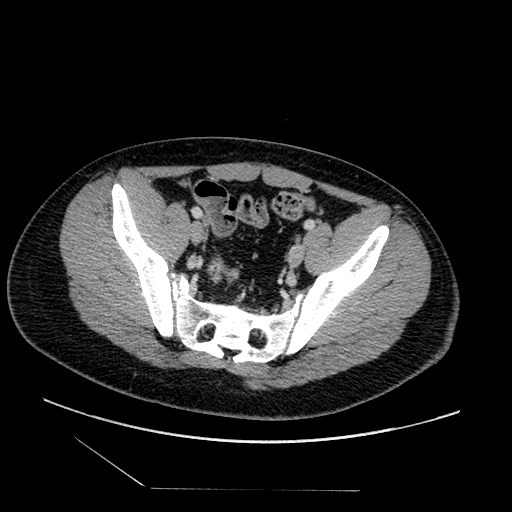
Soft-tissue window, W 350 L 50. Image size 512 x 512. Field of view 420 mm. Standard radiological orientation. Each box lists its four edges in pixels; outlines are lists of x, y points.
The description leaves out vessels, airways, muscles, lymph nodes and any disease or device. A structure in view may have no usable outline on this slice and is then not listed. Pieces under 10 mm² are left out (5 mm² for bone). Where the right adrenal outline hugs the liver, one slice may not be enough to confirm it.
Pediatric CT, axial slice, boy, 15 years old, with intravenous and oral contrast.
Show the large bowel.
Outline (215, 253) (220, 254) (229, 266) (238, 269) (238, 276) (233, 284) (227, 285) (221, 280) (214, 284) (207, 278) (205, 273) (206, 266) (211, 257); outline (291, 190) (303, 195) (311, 195) (315, 199) (315, 208) (312, 211) (307, 210) (301, 212) (297, 219) (295, 220) (286, 219) (275, 214) (271, 207) (271, 202) (277, 193); area 11.6 cm².
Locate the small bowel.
Outline (204, 179) (224, 184) (230, 193) (238, 199) (242, 194) (248, 194) (255, 200) (264, 198) (267, 202) (268, 224) (263, 228) (255, 228) (238, 218) (237, 225) (233, 231) (224, 236) (217, 236) (206, 212) (195, 200) (192, 193) (193, 185); area 17.7 cm².
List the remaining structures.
Bone: outline (115, 184) (126, 194) (140, 236) (164, 259) (171, 290) (172, 282) (178, 288) (183, 276) (189, 285) (187, 292) (194, 300) (233, 306) (257, 316) (271, 316) (290, 310) (297, 296) (301, 295) (297, 315) (279, 354) (264, 362) (235, 362) (233, 358) (241, 352) (240, 349) (218, 344) (223, 355) (217, 357) (189, 347) (178, 333) (176, 301) (171, 291) (172, 333) (168, 336) (160, 333) (142, 294) (135, 266) (113, 232) (111, 192) with a hole (207, 322) (216, 326) (214, 337) (209, 342) (192, 344) (190, 341) (196, 331) with a hole (253, 327) (260, 328) (268, 337) (267, 345) (261, 350) (247, 343) (248, 332); left=172, top=274, right=174, bottom=277; outline (381, 225) (388, 229) (388, 236) (372, 272) (340, 300) (332, 310) (333, 312) (298, 350) (287, 353) (294, 327) (300, 317) (303, 301) (316, 279) (321, 274) (345, 263)
Body surface (skin): outline (189, 136) (254, 138) (308, 148) (368, 170) (407, 196) (437, 233) (457, 283) (457, 320) (449, 347) (441, 358) (392, 391) (339, 413) (310, 419) (247, 421) (172, 409) (127, 397) (74, 373) (33, 348) (16, 328) (6, 297) (10, 259) (30, 218) (67, 178) (93, 160) (135, 144)